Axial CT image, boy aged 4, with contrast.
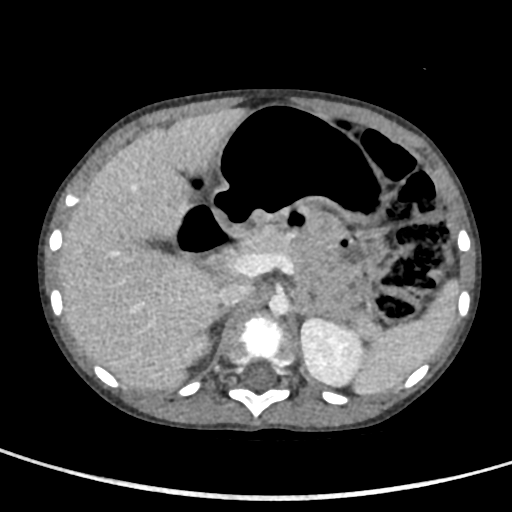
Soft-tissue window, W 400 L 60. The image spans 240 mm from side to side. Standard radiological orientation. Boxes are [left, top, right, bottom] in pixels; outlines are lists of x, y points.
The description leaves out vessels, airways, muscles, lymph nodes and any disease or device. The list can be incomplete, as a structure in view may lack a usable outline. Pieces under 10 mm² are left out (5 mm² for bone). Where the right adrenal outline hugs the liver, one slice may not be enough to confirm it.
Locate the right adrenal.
At [211, 310, 223, 324]; [211, 332, 217, 345].
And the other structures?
Vertebral canal: outline 256,361 266,362 271,366 274,371 275,379 272,386 268,389 255,390 248,387 243,381 242,376 244,369 250,363
Liver: outline 243,107 247,110 224,138 210,168 203,173 182,172 191,194 173,233 144,234 139,238 146,252 180,261 212,277 218,286 217,306 206,328 194,334 183,349 181,359 185,372 179,386 147,389 132,385 99,364 72,332 60,279 60,256 66,230 92,181 127,146 154,130 166,130 181,120
Gallbladder: outline 148,235 162,236 170,239 177,247 179,256 177,258 168,257 144,249 140,242 140,238 142,236
Spleen: outline 451,278 458,282 455,312 433,352 394,385 373,393 355,392 352,382 362,365 368,345 391,328 416,320; [448, 253, 452, 264]
Stomach: outline 271,103 310,110 359,144 383,187 383,208 377,223 349,223 316,200 301,201 270,218 256,216 240,227 233,227 221,218 212,204 212,194 221,184 217,170 220,149 249,112
Pancreas: outline 270,224 274,225 289,242 291,247 291,257 289,259 282,255 271,252 256,254 244,254 242,252 242,241 261,227; outline 360,313 368,316 380,326 381,332 378,335 370,339 366,339 356,330 352,325 352,321 354,317
Duodenum: outline 197,203 208,204 217,216 233,230 238,241 236,244 214,252 208,263 202,267 196,267 189,262 182,255 176,242 176,230 182,216 191,206
Small bowel: outline 297,206 322,210 351,234 379,234 389,247 389,254 378,267 365,300 348,318 316,308 300,309 291,296 296,274 295,241 284,224 284,214
Large bowel: [186, 174, 207, 193]; outline 336,118 375,128 411,150 433,178 441,206 451,224 453,239 446,253 441,281 418,314 410,319 389,323 382,320 371,306 377,278 396,248 392,238 395,228 384,216 392,188 356,136 335,123
Left adrenal: [306, 310, 329, 316]
Right kidney: outline 198,334 207,334 209,347 203,357 198,362 192,365 186,365 183,360 184,351 190,340
Left kidney: outline 309,318 326,320 347,328 359,336 362,343 362,357 355,375 347,384 330,385 313,376 308,370 302,353 301,327 303,322
Bone: [49, 230, 62, 250]; [51, 290, 62, 314]; [66, 195, 78, 206]; [95, 366, 117, 386]; [179, 382, 199, 395]; outline 234,389 246,389 256,395 261,395 268,390 272,389 287,390 289,393 284,399 272,402 255,416 243,402 234,399 230,396 229,392; outline 258,317 264,318 276,324 281,332 281,339 273,357 280,361 289,361 289,363 280,366 271,359 261,355 251,356 245,362 238,361 247,357 249,354 246,349 245,342 240,339 246,328 245,324 252,318; [322, 391, 347, 404]; [405, 365, 428, 387]; [458, 230, 469, 250]; [458, 292, 469, 315]
Body surface (skin): outline 235,89 327,92 379,106 423,132 445,157 463,187 477,226 481,250 481,283 473,321 460,349 444,372 413,402 384,421 358,429 321,433 202,431 151,423 122,411 96,393 68,362 50,331 38,286 38,242 50,202 71,169 108,128 139,108 179,96